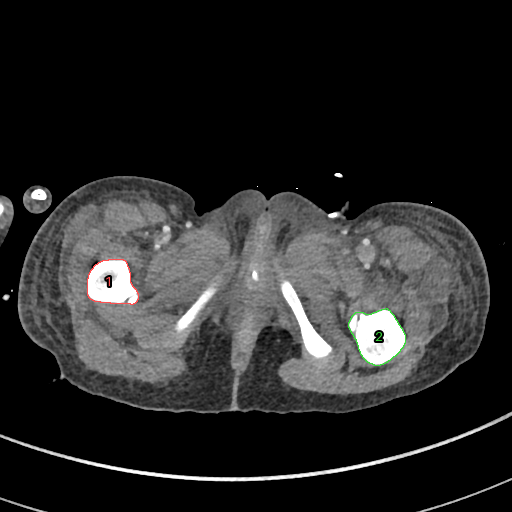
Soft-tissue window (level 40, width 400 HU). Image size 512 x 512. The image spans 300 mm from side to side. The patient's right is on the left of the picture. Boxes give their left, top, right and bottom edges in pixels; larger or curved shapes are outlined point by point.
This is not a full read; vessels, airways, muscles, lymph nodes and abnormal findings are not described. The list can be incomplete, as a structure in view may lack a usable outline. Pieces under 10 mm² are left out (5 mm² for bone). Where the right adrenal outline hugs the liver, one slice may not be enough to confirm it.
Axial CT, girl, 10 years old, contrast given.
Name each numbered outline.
1: right proximal femur
2: left proximal femur
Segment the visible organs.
[{"structure": "right proximal femur", "location": ["left=87, top=259, right=138, bottom=304"]},
{"structure": "left proximal femur", "location": ["left=348, top=308, right=405, bottom=365"]},
{"structure": "other bones", "location": ["left=32, top=190, right=45, bottom=199", "outline (208, 291) (210, 292) (210, 295) (195, 313) (193, 318) (185, 327) (181, 329) (179, 328) (178, 323) (180, 319) (200, 297)", "outline (286, 282) (291, 286) (295, 292) (308, 321) (316, 333) (329, 346) (330, 349) (327, 354) (317, 357) (310, 353) (306, 348) (302, 337) (300, 325) (282, 291) (282, 286)"]},
{"structure": "skin surface", "location": ["left=1, top=196, right=15, bottom=239", "outline (113, 176) (138, 176) (171, 184) (184, 191) (202, 214) (246, 190) (264, 194) (295, 193) (308, 199) (312, 209) (324, 208) (335, 216) (360, 216) (370, 207) (387, 202) (420, 203) (443, 210) (470, 231) (485, 261) (489, 305) (481, 341) (467, 360) (435, 385) (351, 413) (156, 411) (87, 393) (60, 376) (53, 358) (31, 339) (20, 321) (16, 292) (26, 252) (40, 223) (38, 216) (23, 206) (22, 200) (33, 188) (42, 188) (59, 199) (90, 182)"]}]